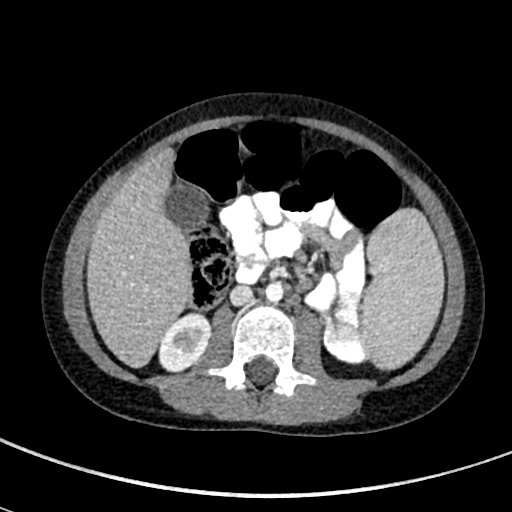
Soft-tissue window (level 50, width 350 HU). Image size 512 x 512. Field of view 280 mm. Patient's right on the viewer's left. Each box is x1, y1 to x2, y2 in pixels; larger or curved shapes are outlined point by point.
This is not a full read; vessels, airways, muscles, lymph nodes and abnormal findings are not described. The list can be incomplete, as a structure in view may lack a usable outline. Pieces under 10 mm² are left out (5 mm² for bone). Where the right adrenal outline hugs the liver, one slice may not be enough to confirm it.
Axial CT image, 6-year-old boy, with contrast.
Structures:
Liver: outline [166, 148, 172, 148, 173, 153, 162, 209, 183, 238, 188, 294, 183, 310, 167, 329, 147, 363, 133, 367, 109, 349, 98, 330, 88, 294, 88, 256, 96, 227, 110, 201, 147, 161]; about 44.8 cm² on this slice
Gallbladder: x1=164 y1=185 x2=209 y2=226; about 4.6 cm² on this slice
Spleen: outline [403, 208, 420, 211, 433, 232, 443, 266, 443, 298, 435, 323, 421, 348, 402, 365, 385, 369, 372, 362, 362, 343, 360, 309, 364, 290, 372, 279, 367, 257, 370, 235, 377, 225]; about 31.0 cm² on this slice
Small intestine: outline [327, 149, 336, 149, 343, 154, 331, 194, 333, 204, 363, 235, 365, 283, 359, 302, 357, 331, 367, 359, 359, 363, 343, 361, 328, 351, 323, 342, 324, 320, 302, 301, 329, 266, 326, 252, 315, 242, 303, 243, 292, 256, 270, 262, 254, 283, 240, 283, 235, 279, 236, 255, 230, 232, 218, 216, 221, 208, 233, 204, 242, 194, 269, 193, 294, 184, 307, 159, 315, 152]; about 42.9 cm² on this slice
Large intestine: outline [254, 119, 281, 120, 301, 132, 303, 148, 296, 156, 301, 161, 301, 168, 293, 182, 263, 191, 250, 186, 242, 175, 237, 198, 230, 203, 219, 204, 174, 174, 176, 148, 187, 136, 210, 127, 231, 128, 239, 135, 242, 127] with a hole [240, 142, 254, 155, 247, 158, 242, 164, 239, 155]; outline [205, 223, 218, 227, 233, 251, 233, 280, 224, 298, 216, 307, 208, 310, 195, 310, 189, 305, 190, 272, 184, 231, 187, 228, 198, 228]; outline [358, 149, 367, 150, 386, 164, 403, 188, 403, 198, 399, 206, 381, 221, 369, 227, 362, 227, 350, 220, 337, 206, 333, 196, 345, 159]; about 45.5 cm² on this slice
Right kidney: x1=160 y1=313 x2=209 y2=371; about 6.3 cm² on this slice
Skeleton: outline [260, 307, 273, 308, 289, 320, 293, 331, 291, 366, 299, 374, 309, 376, 315, 381, 297, 383, 290, 395, 275, 391, 278, 387, 276, 378, 279, 366, 265, 353, 250, 356, 243, 364, 245, 376, 243, 387, 238, 388, 234, 385, 228, 388, 223, 375, 209, 372, 210, 370, 220, 371, 231, 363, 239, 321, 249, 312]
Outer skin contour: outline [261, 91, 324, 99, 379, 124, 409, 146, 435, 172, 452, 194, 471, 229, 481, 260, 485, 290, 483, 326, 477, 350, 465, 376, 449, 397, 410, 423, 386, 431, 336, 437, 261, 431, 161, 429, 121, 419, 97, 406, 71, 383, 54, 356, 42, 317, 42, 271, 56, 225, 82, 184, 119, 147, 171, 112, 223, 94]